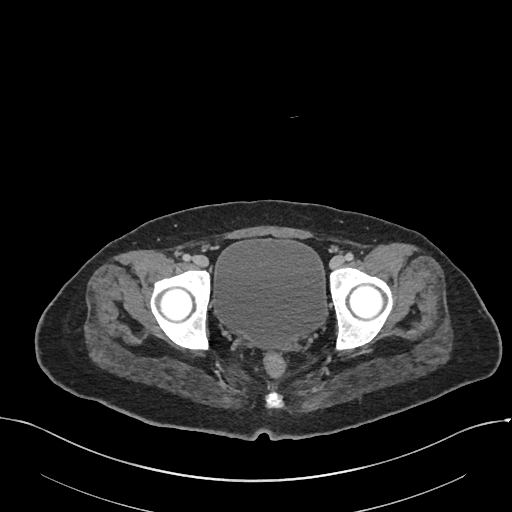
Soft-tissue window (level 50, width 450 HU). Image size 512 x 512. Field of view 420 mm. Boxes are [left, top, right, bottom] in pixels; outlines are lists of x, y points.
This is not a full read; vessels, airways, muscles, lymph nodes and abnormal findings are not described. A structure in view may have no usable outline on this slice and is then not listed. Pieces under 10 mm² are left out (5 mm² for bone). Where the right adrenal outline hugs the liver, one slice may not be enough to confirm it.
Axial CT image, boy, 15 years old, contrast given.
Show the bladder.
Outline 258,238 286,239 305,244 318,255 323,265 327,317 312,332 280,348 264,348 248,341 227,328 214,311 214,274 219,255 231,244; area 70.4 cm².
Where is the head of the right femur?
Outline 170,287 183,288 189,292 193,298 193,311 188,318 183,321 173,322 168,320 161,314 158,308 158,299 160,294; area 7.1 cm².
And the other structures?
Rectum: outline 269,351 280,354 283,357 285,363 285,371 277,379 273,379 268,375 263,364 264,356; area 3.4 cm²
Head of the left femur: outline 360,284 371,284 377,287 385,297 384,306 380,314 369,320 360,319 356,317 348,307 347,299 350,292; area 7.4 cm²
Remaining bones: outline 189,270 203,270 209,275 209,298 205,311 205,335 207,339 207,347 205,349 193,349 175,343 161,328 150,304 154,285 158,281 with a hole 170,286 183,287 191,293 195,301 195,308 192,314 188,319 180,323 168,321 160,314 157,308 159,294; [268, 393, 279, 405]; outline 341,268 354,268 380,279 389,288 392,302 391,309 383,324 369,341 362,345 344,349 336,347 338,319 330,289 331,273 with a hole 360,283 371,283 377,286 386,297 385,306 381,314 369,321 356,318 347,307 346,299 349,292
Body surface (skin): outline 255,200 321,204 372,216 424,236 469,279 491,315 501,339 501,358 496,369 478,381 404,411 329,435 305,439 266,436 235,439 201,431 158,427 75,395 46,375 34,347 40,317 60,289 99,250 161,216 197,206